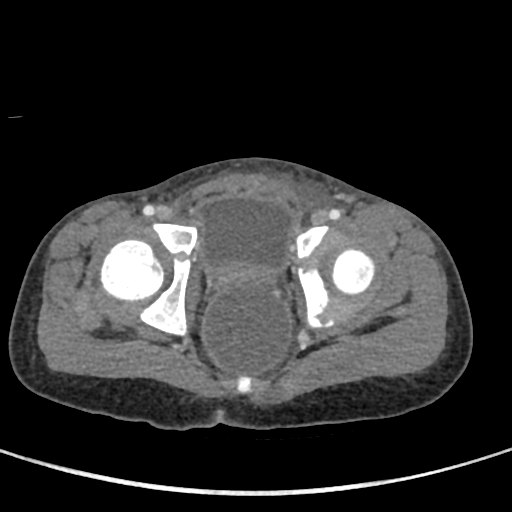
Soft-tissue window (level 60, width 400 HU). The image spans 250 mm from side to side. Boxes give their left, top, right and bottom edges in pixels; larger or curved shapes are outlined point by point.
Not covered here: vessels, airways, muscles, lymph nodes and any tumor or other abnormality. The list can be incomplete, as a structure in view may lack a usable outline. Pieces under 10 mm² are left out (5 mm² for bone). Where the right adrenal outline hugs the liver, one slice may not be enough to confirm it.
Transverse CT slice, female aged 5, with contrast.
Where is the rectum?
Outline (235, 284) (263, 286) (277, 294) (289, 311) (292, 322) (289, 349) (282, 361) (271, 369) (252, 374) (230, 373) (219, 368) (204, 347) (202, 326) (206, 308) (220, 290).
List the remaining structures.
Bladder: outline (234, 193) (267, 196) (291, 210) (293, 236) (287, 264) (282, 271) (267, 273) (234, 269) (219, 273) (202, 261) (196, 210) (206, 198)
Uterus with cervix: outline (230, 272) (258, 273) (268, 277) (270, 279) (270, 282) (268, 284) (263, 284) (258, 282) (244, 281) (233, 282) (220, 286) (217, 282) (218, 278)
Head of the right femur: outline (124, 240) (138, 240) (147, 243) (163, 270) (163, 280) (159, 289) (143, 299) (120, 299) (106, 290) (101, 282) (101, 269) (108, 252) (114, 245)
Head of the left femur: outline (349, 249) (358, 249) (366, 253) (371, 259) (373, 266) (373, 273) (369, 285) (363, 291) (355, 294) (349, 294) (341, 291) (333, 281) (335, 263) (340, 254)
Remaining bones: outline (175, 259) (180, 262) (188, 260) (190, 264) (184, 293) (185, 331) (183, 334) (164, 331) (146, 323) (141, 318) (143, 311) (172, 284) (174, 279); outline (154, 224) (175, 224) (181, 226) (194, 227) (196, 230) (196, 241) (194, 246) (188, 254) (183, 250) (172, 253) (160, 239) (158, 233) (154, 229); left=238, top=378, right=249, bottom=390; outline (319, 226) (327, 227) (319, 243) (313, 248) (307, 256) (299, 257) (297, 249) (297, 238) (311, 228); outline (300, 268) (303, 273) (316, 270) (326, 291) (327, 302) (321, 312) (315, 316) (321, 324) (319, 326) (313, 326) (308, 321) (306, 297) (298, 273)
Body surface (skin): outline (243, 157) (280, 159) (319, 170) (405, 208) (438, 235) (461, 278) (472, 321) (471, 353) (464, 370) (450, 389) (424, 407) (384, 419) (277, 431) (213, 427) (168, 432) (73, 409) (27, 388) (10, 361) (9, 328) (26, 268) (47, 232) (70, 211) (97, 198) (144, 188) (204, 164)